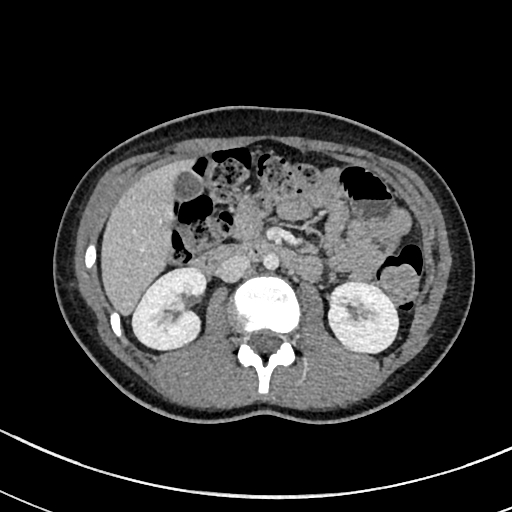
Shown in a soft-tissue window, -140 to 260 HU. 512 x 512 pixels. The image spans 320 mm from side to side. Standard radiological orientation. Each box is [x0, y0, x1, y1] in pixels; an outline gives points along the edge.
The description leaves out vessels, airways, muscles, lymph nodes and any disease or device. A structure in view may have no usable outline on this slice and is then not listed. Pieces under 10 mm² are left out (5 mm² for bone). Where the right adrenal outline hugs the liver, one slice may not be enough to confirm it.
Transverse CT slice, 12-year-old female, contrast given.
Anatomy:
Liver: outline 192,157 190,165 178,170 170,184 172,203 165,264 147,284 129,315 123,315 110,302 101,275 101,244 110,214 123,193 140,176 159,166
Right kidney: outline 181,267 197,268 205,278 203,292 184,299 184,307 199,317 200,331 193,340 180,347 167,350 148,347 134,334 132,314 145,292 158,278
Large bowel: outline 236,146 246,146 254,152 273,151 296,163 312,164 320,171 319,183 302,195 283,199 265,214 258,211 252,202 259,184 251,175 242,185 241,196 231,206 231,232 204,251 195,265 169,267 173,203 175,200 192,200 204,190 202,179 191,166 203,154; [376, 242, 424, 312]
Gallbladder: [173, 169, 202, 201]
Duodenum: outline 260,240 292,249 297,255 298,260 296,265 292,269 284,269 278,255 273,251 258,262 252,261 247,255 244,254 231,255 210,274 206,273 200,265 200,259 204,254 220,246 244,245
Small bowel: [231, 193, 264, 240]; outline 350,163 371,170 386,183 398,206 409,212 412,226 401,237 397,247 379,261 372,282 348,279 350,274 346,271 327,269 323,270 319,281 308,281 295,269 300,255 320,256 325,252 324,230 328,210 317,208 307,219 288,221 276,214 276,208 285,200 315,190 321,183 324,169
Vertebral canal: [250, 332, 279, 353]
Left kidney: outline 346,282 363,282 374,286 393,304 399,325 395,338 384,350 376,353 355,351 343,345 333,333 327,316 330,293
Bone: [85, 246, 95, 267]; [111, 313, 120, 335]; outline 256,277 279,278 293,291 299,308 299,316 297,324 288,332 276,332 266,327 251,331 244,328 248,319 243,315 239,316 234,296 241,285; outline 284,342 287,342 291,346 294,358 286,366 278,364 272,370 267,392 260,393 258,391 259,380 256,369 252,365 245,366 239,360 238,352 240,346 242,344 249,346 253,352 259,356 262,365 265,367 268,364 270,356 274,354
Body surface (skin): outline 223,106 318,110 365,124 418,154 444,180 457,201 471,238 475,265 473,293 465,321 436,366 409,392 386,407 337,423 304,423 272,415 221,423 173,419 142,406 122,392 87,355 66,324 56,298 52,262 60,220 80,180 106,153 132,136 180,116